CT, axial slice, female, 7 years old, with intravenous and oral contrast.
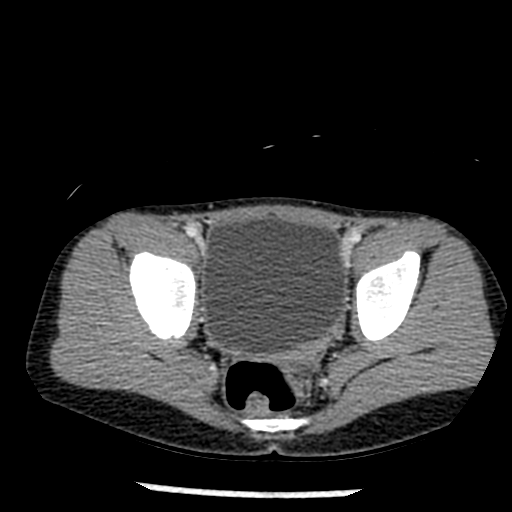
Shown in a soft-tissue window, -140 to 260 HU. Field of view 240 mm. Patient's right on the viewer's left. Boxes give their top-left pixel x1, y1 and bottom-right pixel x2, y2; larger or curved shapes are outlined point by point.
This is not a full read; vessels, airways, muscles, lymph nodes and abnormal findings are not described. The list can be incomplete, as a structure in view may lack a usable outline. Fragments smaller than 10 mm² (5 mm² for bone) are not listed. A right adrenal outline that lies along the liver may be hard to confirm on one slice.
Anatomy:
Bladder: outline [259, 217, 328, 226, 339, 234, 346, 275, 341, 315, 320, 340, 289, 353, 228, 351, 210, 340, 205, 327, 203, 263, 208, 231, 217, 223]; area 38.3 cm²
Rectum: outline [236, 358, 271, 359, 301, 369, 307, 377, 307, 392, 303, 401, 291, 411, 273, 415, 243, 414, 230, 409, 223, 398, 222, 377, 227, 362]; area 9.4 cm²
Bone: outline [142, 252, 185, 264, 193, 275, 195, 291, 191, 319, 179, 337, 173, 335, 166, 339, 158, 337, 138, 310, 129, 276, 134, 257]; outline [286, 418, 295, 420, 304, 419, 306, 420, 306, 422, 302, 423, 293, 429, 278, 429, 274, 431, 253, 429, 243, 422, 243, 420, 247, 419, 261, 420]; outline [406, 251, 413, 251, 419, 256, 417, 281, 406, 314, 391, 333, 378, 340, 370, 340, 364, 335, 359, 324, 356, 303, 357, 284, 364, 274, 398, 260]
Body surface (skin): outline [250, 196, 306, 198, 357, 208, 418, 212, 448, 223, 476, 246, 499, 283, 505, 309, 495, 344, 479, 379, 448, 422, 415, 439, 344, 457, 234, 457, 186, 451, 141, 439, 60, 407, 43, 395, 28, 368, 28, 340, 48, 275, 72, 238, 95, 222, 128, 208]